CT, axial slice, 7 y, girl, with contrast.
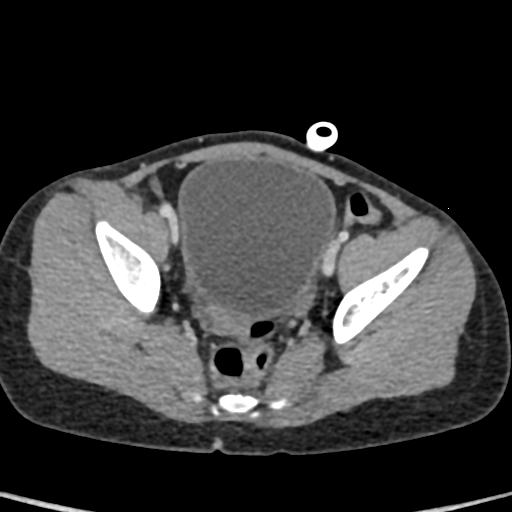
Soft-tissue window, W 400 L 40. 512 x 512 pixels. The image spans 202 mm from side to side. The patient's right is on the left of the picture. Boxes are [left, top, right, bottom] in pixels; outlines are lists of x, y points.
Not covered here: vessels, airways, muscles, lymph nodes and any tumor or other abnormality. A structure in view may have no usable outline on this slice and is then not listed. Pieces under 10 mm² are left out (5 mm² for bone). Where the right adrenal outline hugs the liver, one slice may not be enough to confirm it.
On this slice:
Large bowel at [212, 325, 243, 336]; outline 354,192 360,192 364,194 370,205 381,213 381,218 378,223 371,224 363,222 354,222 347,226 343,224 348,196; area 1.8 cm². Bladder: outline 238,156 266,157 305,170 329,189 335,208 331,233 305,289 286,307 253,317 223,311 200,293 186,263 179,219 179,193 188,174 210,160; area 31.1 cm². Rectum: outline 263,317 274,317 278,320 274,334 267,341 272,348 272,359 263,379 255,386 216,388 212,384 209,373 209,361 214,351 223,344 239,340 250,322; area 5.1 cm². Uterus with cervix: [217, 314, 243, 329]. Gonad: [295, 290, 314, 316]. The bone is at outline 102,221 141,248 157,267 159,291 151,311 144,312 137,308 121,292 114,281 96,236 96,226; [220, 395, 257, 411]; outline 418,248 425,248 427,255 413,279 354,336 342,343 337,342 334,337 333,321 345,295 360,284 386,271. Body surface (skin): outline 234,130 283,132 304,148 354,160 430,202 461,227 489,265 510,302 510,307 507,307 511,336 510,391 486,415 458,429 369,449 325,455 240,457 142,449 62,433 30,421 1,397 4,393 0,387 1,227 33,194 63,176 130,158 178,140.